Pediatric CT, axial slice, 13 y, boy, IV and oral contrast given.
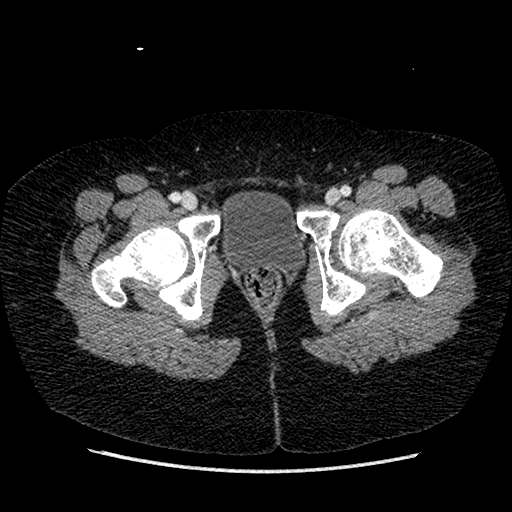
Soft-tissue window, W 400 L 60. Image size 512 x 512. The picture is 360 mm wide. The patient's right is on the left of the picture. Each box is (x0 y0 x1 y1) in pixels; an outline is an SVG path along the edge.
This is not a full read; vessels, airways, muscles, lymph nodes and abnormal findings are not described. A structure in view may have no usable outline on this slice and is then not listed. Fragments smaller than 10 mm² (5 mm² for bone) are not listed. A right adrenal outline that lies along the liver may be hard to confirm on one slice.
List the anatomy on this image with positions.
| Organ or tissue | Where |
|---|---|
| Right femoral head | outline M160 227L172 230L185 244L188 256L183 272L174 280L160 285L147 283L134 276H123L118 280V284L126 297L125 303L113 306L104 301L94 288L93 270L106 259L119 255L139 234Z |
| Urinary bladder | outline M249 190L280 196L291 207L304 251V261L300 268L291 270L276 265L238 268L227 258L224 251L222 209L232 194Z |
| Rectum | (245 267 282 312) |
| Left proximal femur | outline M370 210L391 215L411 238L440 260L439 276L430 291L417 296L410 292L400 277L390 271L361 272L344 263L339 251L342 231L354 216Z |
| Other bones | outline M198 215H217L220 220V227L219 231L208 239L202 249L203 251L205 250V257L200 284L201 315L196 319L188 320L184 319L172 305L165 302L159 294L165 284L175 280L179 282L193 273L195 259L191 249L192 245L189 238L179 230L178 223L184 218Z; outline M306 210H325L339 216L337 225L331 231L329 238L331 243L328 252L329 264L335 271L341 272L365 286L364 293L358 299L336 314L331 315L321 309L323 297L322 279L318 260L313 250L315 241L310 233L303 231L297 224V213Z |
| Skin surface | outline M259 109L329 114L374 130L443 134L468 142L489 156L510 217V294L491 354L470 394L452 416L429 429L350 451L325 454L274 451L253 457H224L182 453L114 437L62 415L49 405L32 379L18 349L1 294V217L12 186L47 158L80 144L119 137L149 138L176 122L201 114Z |